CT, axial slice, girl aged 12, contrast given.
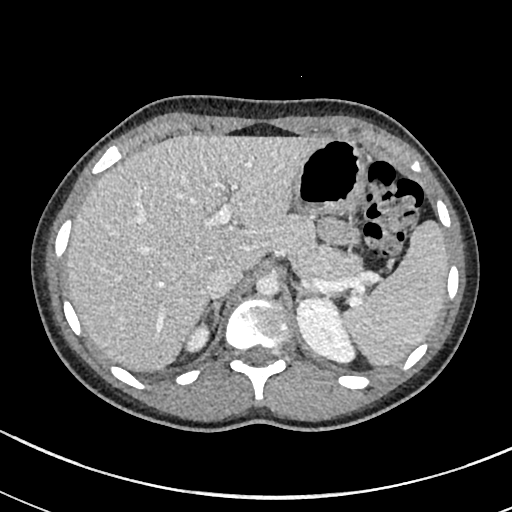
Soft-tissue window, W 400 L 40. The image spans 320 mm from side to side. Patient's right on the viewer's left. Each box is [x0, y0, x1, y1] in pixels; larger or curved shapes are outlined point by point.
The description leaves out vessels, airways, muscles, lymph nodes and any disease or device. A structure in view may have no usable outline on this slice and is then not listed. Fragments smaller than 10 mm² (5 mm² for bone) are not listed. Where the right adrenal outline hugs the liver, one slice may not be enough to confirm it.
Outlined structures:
[{"structure": "spinal canal", "location": ["[244, 346, 270, 367]"]},
{"structure": "liver", "location": ["outline 187,135 321,139 299,161 292,180 289,207 271,226 267,253 224,294 206,301 168,365 156,371 135,371 105,354 82,323 67,272 70,235 84,199 104,173 154,144"]},
{"structure": "spleen", "location": ["outline 427,220 438,224 447,252 447,279 441,307 427,334 409,353 388,365 375,366 354,341 342,314 362,306 370,292 398,268 407,253 413,231"]},
{"structure": "stomach", "location": ["outline 336,137 353,142 359,148 363,159 361,193 354,210 347,215 306,209 295,197 295,181 304,158 320,143"]},
{"structure": "pancreas", "location": ["outline 292,213 301,214 313,221 318,246 330,246 357,256 363,261 363,268 353,275 337,280 298,276 286,253 272,245 274,225"]},
{"structure": "small intestine", "location": ["[317, 217, 360, 246]"]},
{"structure": "large intestine", "location": ["outline 372,157 389,161 418,181 425,190 425,201 417,223 401,254 391,259 370,253 362,236 365,172"]},
{"structure": "right adrenal gland", "location": ["outline 214,300 220,302 221,307 219,309 219,318 215,327 212,330 211,325 214,311 212,309 209,311 203,323 202,317"]},
{"structure": "left adrenal gland", "location": ["[289, 280, 313, 305]"]},
{"structure": "right kidney", "location": ["[184, 325, 209, 352]"]},
{"structure": "left kidney", "location": ["outline 310,298 329,298 332,300 355,351 356,356 353,360 349,362 333,361 315,351 305,341 298,327 296,309 303,300"]},
{"structure": "bones", "location": ["[56, 222, 71, 254]", "outline 67,302 72,307 79,322 79,332 77,333 72,329 68,323 64,313 64,304", "outline 112,146 114,146 117,149 120,155 119,159 105,169 98,172 94,172 93,169 95,165 106,151", "outline 114,367 121,368 128,372 142,385 142,387 135,387 116,377 112,372 112,368", "[177, 370, 198, 384]", "outline 249,300 263,300 269,304 268,307 254,306 249,311 256,319 255,326 265,336 276,340 274,345 267,347 258,343 246,348 239,348 235,347 227,340 226,329 231,315 241,304", "outline 235,360 238,360 248,366 255,368 264,368 278,360 282,360 285,366 281,371 270,375 266,379 263,384 262,396 258,399 256,397 252,382 248,376 241,371 236,371 231,366 231,363", "[339, 376, 367, 389]", "outline 421,345 425,345 426,347 423,355 410,367 405,368 404,365 410,354", "[412, 163, 419, 170]", "[438, 202, 449, 225]", "[448, 268, 457, 296]"]},
{"structure": "skin surface", "location": ["outline 188,94 257,100 333,98 357,102 398,122 436,162 469,216 477,243 479,283 473,311 458,347 441,371 419,392 384,413 339,429 298,431 253,424 224,431 188,431 154,423 115,407 86,387 64,364 46,334 32,285 30,257 40,217 68,172 109,131 152,102"]}]